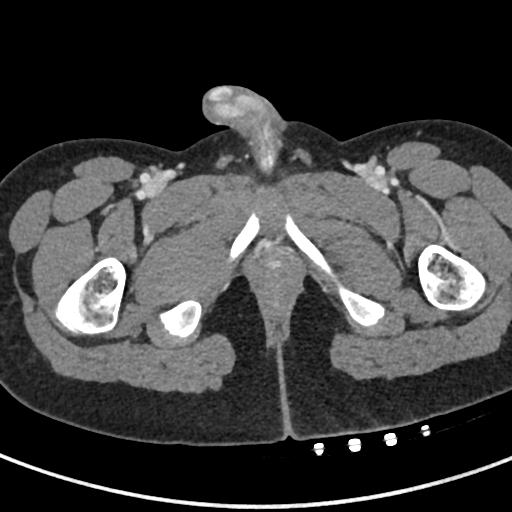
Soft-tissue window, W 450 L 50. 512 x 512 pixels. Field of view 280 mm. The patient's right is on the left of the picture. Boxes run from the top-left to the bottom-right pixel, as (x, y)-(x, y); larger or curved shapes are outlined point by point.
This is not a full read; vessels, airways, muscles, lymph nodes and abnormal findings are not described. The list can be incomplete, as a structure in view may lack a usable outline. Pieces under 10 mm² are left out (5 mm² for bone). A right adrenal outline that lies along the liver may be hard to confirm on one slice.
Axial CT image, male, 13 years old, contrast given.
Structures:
The right proximal femur is at outline (111, 256) (125, 269) (123, 292) (113, 326) (104, 332) (94, 334) (73, 331) (65, 326) (55, 313) (60, 299) (84, 273). Left proximal femur: outline (430, 244) (443, 247) (468, 262) (482, 275) (485, 281) (484, 288) (480, 297) (473, 304) (464, 309) (449, 310) (436, 307) (429, 301) (420, 283) (418, 257). The other bones are at (160, 300)-(201, 337); outline (252, 214) (254, 214) (258, 219) (258, 230) (244, 249) (234, 258) (232, 258) (230, 255) (232, 245); outline (288, 216) (291, 218) (297, 228) (321, 254) (330, 270) (329, 273) (318, 265) (292, 239) (285, 225) (286, 218); outline (341, 287) (372, 302) (379, 304) (383, 308) (383, 315) (374, 324) (361, 324) (350, 315) (340, 295) (339, 289). Skin surface at outline (218, 86) (240, 86) (256, 92) (287, 118) (339, 138) (347, 139) (399, 122) (436, 118) (471, 124) (510, 142) (509, 391) (416, 423) (394, 425) (379, 431) (355, 430) (308, 441) (288, 437) (274, 443) (208, 447) (141, 443) (91, 435) (29, 409) (1, 389) (1, 175) (43, 148) (80, 138) (120, 138) (172, 149) (188, 146) (208, 130) (203, 101) (207, 93).